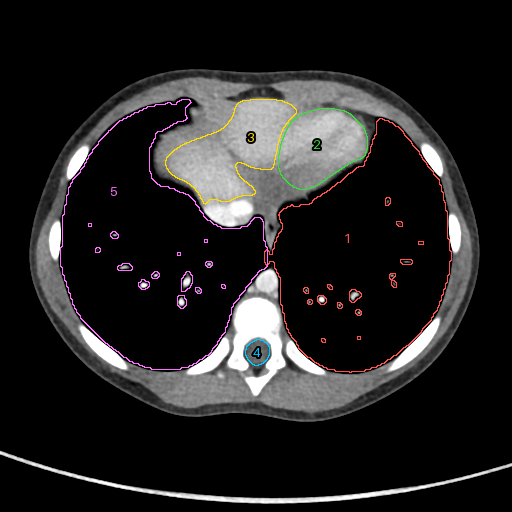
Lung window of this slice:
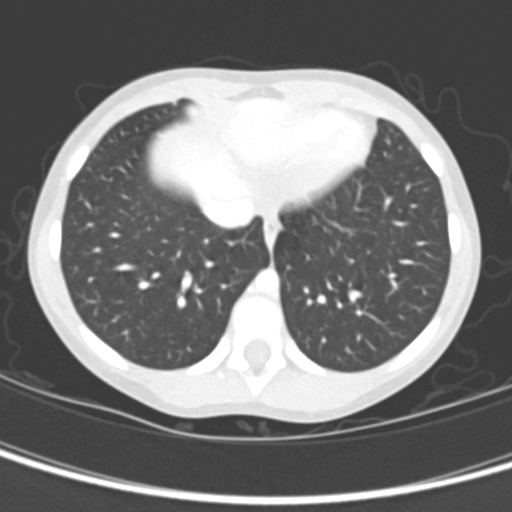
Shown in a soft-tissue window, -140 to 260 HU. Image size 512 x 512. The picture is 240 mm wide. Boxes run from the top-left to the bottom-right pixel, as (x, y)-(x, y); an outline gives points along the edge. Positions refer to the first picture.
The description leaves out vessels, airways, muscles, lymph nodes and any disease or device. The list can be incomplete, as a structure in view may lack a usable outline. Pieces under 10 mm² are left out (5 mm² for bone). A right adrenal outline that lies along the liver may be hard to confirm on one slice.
Axial CT image, 5-year-old girl, contrast given.
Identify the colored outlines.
1: left lung
2: heart
3: liver
4: vertebral canal
5: right lung
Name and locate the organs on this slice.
Vertebral canal at (245, 339)-(269, 365). The right lung is at outline (181, 99) (191, 102) (185, 108) (187, 118) (155, 134) (149, 148) (151, 177) (161, 186) (188, 194) (203, 215) (222, 228) (246, 226) (254, 217) (260, 217) (267, 247) (267, 266) (257, 273) (233, 304) (225, 332) (208, 355) (180, 369) (151, 369) (123, 357) (76, 312) (60, 266) (62, 215) (72, 179) (108, 130) (119, 120) (147, 106) (167, 102) (175, 104) with a hole (187, 271) (192, 282) (182, 291) (181, 279). The left lung is at outline (379, 118) (392, 122) (403, 131) (439, 179) (447, 211) (447, 237) (451, 251) (449, 274) (437, 310) (408, 345) (376, 367) (364, 371) (335, 371) (307, 357) (288, 332) (280, 304) (280, 278) (272, 261) (265, 264) (264, 251) (267, 249) (272, 253) (282, 228) (278, 214) (283, 208) (310, 203) (364, 164). Heart at outline (319, 108) (334, 108) (350, 113) (365, 130) (367, 149) (362, 158) (349, 163) (319, 184) (299, 189) (290, 185) (280, 174) (280, 144) (294, 118). Esophagus: (265, 218)-(277, 244). Liver at outline (250, 99) (282, 100) (291, 104) (296, 113) (281, 132) (271, 169) (254, 168) (240, 162) (235, 165) (239, 175) (255, 193) (229, 201) (210, 199) (205, 204) (192, 186) (168, 171) (166, 157) (180, 145) (222, 128) (231, 118) (236, 104). Bone: (49, 222)-(60, 258); (67, 146)-(87, 178); outline (81, 326) (88, 330) (101, 342) (116, 353) (124, 362) (126, 367) (123, 369) (115, 366) (98, 355) (84, 339) (80, 330); outline (223, 338) (227, 339) (229, 348) (227, 353) (218, 364) (208, 371) (198, 374) (189, 374) (187, 372) (188, 370) (208, 357) (217, 348); outline (250, 298) (262, 298) (275, 306) (279, 315) (277, 333) (281, 341) (281, 356) (284, 361) (284, 365) (276, 370) (256, 395) (253, 394) (241, 371) (228, 365) (228, 360) (234, 349) (233, 340) (237, 333) (234, 325) (235, 314) (238, 306) with a hole (257, 336) (263, 337) (269, 342) (271, 357) (256, 378) (252, 375) (242, 352) (244, 345) (251, 338); outline (289, 341) (291, 341) (295, 347) (308, 360) (319, 367) (324, 372) (322, 374) (317, 374) (310, 372) (299, 366) (288, 355) (286, 351) (286, 346); outline (437, 318) (439, 320) (437, 329) (426, 346) (408, 362) (391, 370) (390, 367) (397, 358); (422, 144)-(442, 175); (449, 215)-(460, 251). Body surface (skin) at outline (186, 69) (245, 72) (327, 70) (360, 76) (402, 98) (443, 141) (456, 164) (473, 210) (479, 245) (477, 276) (469, 303) (452, 337) (440, 354) (405, 385) (365, 407) (316, 421) (245, 413) (178, 415) (153, 407) (109, 383) (90, 369) (60, 336) (39, 300) (29, 264) (34, 216) (50, 172) (74, 132) (114, 94) (143, 78).